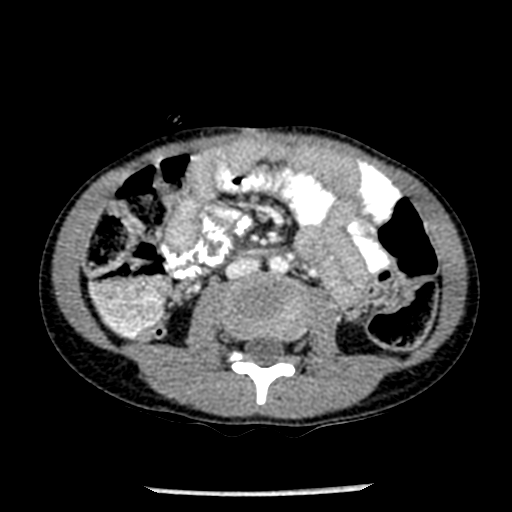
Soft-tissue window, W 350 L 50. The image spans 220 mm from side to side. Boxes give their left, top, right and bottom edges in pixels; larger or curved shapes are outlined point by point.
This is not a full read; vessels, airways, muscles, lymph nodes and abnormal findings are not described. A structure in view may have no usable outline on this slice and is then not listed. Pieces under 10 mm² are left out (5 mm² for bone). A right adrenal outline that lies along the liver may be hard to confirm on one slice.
Axial CT image, male, 5 years old, with intravenous and oral contrast.
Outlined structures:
[{"structure": "large intestine", "location": ["outline (180, 153) (193, 153) (194, 168) (159, 238) (163, 269) (173, 285) (163, 314) (167, 333) (141, 342) (127, 340) (114, 332) (94, 307) (82, 267) (84, 249) (97, 216) (116, 186) (146, 164)", "outline (402, 195) (408, 196) (421, 214) (435, 243) (440, 266) (439, 302) (435, 317) (423, 343) (408, 351) (380, 346) (366, 326) (372, 311) (369, 282) (377, 272) (396, 262) (381, 245) (376, 231) (393, 209) (396, 199)"]},
{"structure": "small intestine", "location": ["outline (251, 136) (286, 138) (351, 154) (401, 190) (402, 193) (394, 196) (385, 217) (374, 228) (377, 243) (392, 263) (378, 267) (368, 275) (364, 288) (368, 306) (359, 319) (351, 320) (346, 316) (317, 268) (294, 252) (293, 241) (300, 225) (291, 211) (278, 199) (254, 191) (235, 189) (222, 191) (218, 196) (229, 206) (247, 212) (253, 220) (251, 230) (236, 243) (228, 262) (203, 275) (180, 280) (170, 276) (165, 267) (162, 239) (170, 216) (190, 189) (198, 161) (197, 153) (221, 142)"]},
{"structure": "duodenum", "location": ["left=239, top=248, right=280, bottom=255"]},
{"structure": "spinal canal", "location": ["left=246, top=340, right=281, bottom=365"]},
{"structure": "bones", "location": ["outline (236, 361) (251, 362) (261, 368) (268, 368) (277, 363) (288, 363) (293, 366) (294, 372) (290, 376) (281, 375) (275, 378) (267, 388) (265, 401) (262, 404) (259, 404) (257, 402) (256, 385) (254, 381) (248, 374) (239, 374) (232, 368) (232, 364)"]},
{"structure": "skin surface", "location": ["outline (274, 125) (314, 126) (352, 137) (417, 172) (448, 202) (469, 238) (479, 280) (477, 316) (458, 359) (434, 384) (405, 403) (376, 416) (324, 427) (203, 424) (175, 415) (134, 409) (93, 386) (60, 355) (47, 332) (40, 307) (42, 253) (63, 207) (95, 173) (178, 128)"]}]